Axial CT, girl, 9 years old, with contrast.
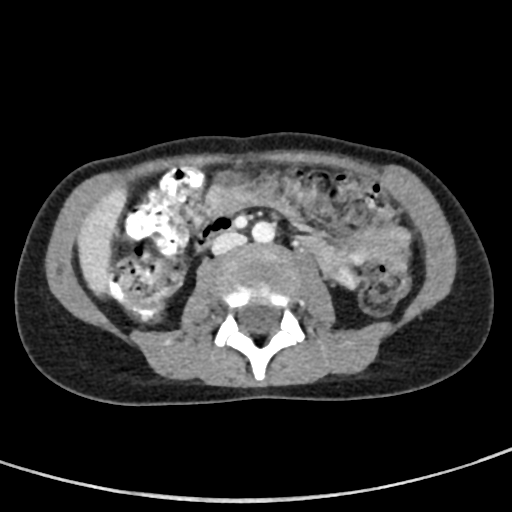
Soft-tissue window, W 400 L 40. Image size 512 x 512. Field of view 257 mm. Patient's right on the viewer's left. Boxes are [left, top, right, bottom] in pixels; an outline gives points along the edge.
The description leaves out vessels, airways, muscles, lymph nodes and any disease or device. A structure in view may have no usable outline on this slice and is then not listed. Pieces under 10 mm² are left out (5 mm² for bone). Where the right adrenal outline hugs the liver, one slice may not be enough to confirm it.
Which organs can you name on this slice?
Liver, duodenum, small intestine and large intestine.
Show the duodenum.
Outline 220,214 233,215 234,229 231,231 219,233 213,238 204,251 196,251 194,248 194,243 201,227 209,220.
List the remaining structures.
Liver: outline 120,182 126,185 126,197 111,233 108,283 99,296 89,288 84,278 77,237 92,203
Small intestine: outline 246,181 251,182 262,192 299,210 304,220 298,221 289,218 276,209 266,205 255,205 231,213 220,213 210,219 206,217 203,197 207,188 214,185 237,186; outline 393,222 405,224 412,234 408,270 402,271 384,259 371,257 353,266 357,281 355,289 346,288 329,279 320,269 314,255 291,237 293,233 324,238 339,235 351,237
Large intestine: outline 186,165 206,172 230,168 248,175 239,184 213,184 204,190 205,221 190,248 185,276 165,302 159,318 153,323 140,323 128,317 106,293 112,264 132,248 122,238 122,224 130,206 143,202 145,192 166,171; outline 281,165 320,168 331,174 348,172 371,178 379,182 388,196 401,206 401,219 346,235 256,185 254,178 261,170; outline 370,259 383,260 401,272 408,274 412,279 407,294 397,301 392,312 386,316 377,317 369,315 362,311 358,305 358,279 354,267
Bones: outline 286,310 295,318 304,337 301,341 282,347 275,352 269,358 265,366 264,377 260,380 256,379 251,362 244,353 226,343 219,346 215,342 220,327 230,315 236,323 237,330 249,338 257,348 261,349 265,347 281,329 281,322; [225, 288, 250, 307]; [269, 294, 287, 305]
Skin surface: outline 275,131 317,133 394,150 423,164 448,187 471,220 492,275 493,315 487,337 476,355 459,371 433,385 398,395 351,400 265,398 184,405 119,405 77,395 47,378 32,362 20,339 14,289 28,231 57,184 88,162 166,140 205,134 251,135